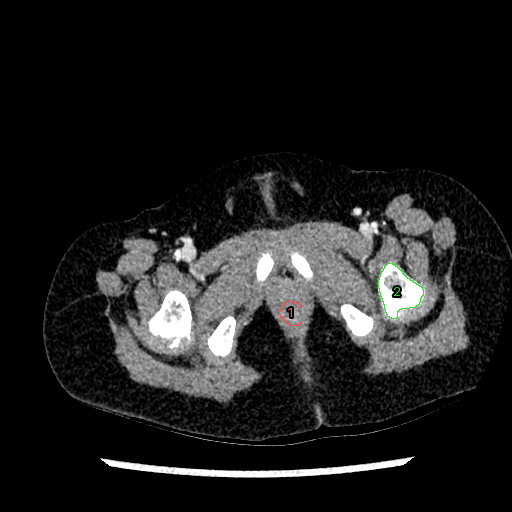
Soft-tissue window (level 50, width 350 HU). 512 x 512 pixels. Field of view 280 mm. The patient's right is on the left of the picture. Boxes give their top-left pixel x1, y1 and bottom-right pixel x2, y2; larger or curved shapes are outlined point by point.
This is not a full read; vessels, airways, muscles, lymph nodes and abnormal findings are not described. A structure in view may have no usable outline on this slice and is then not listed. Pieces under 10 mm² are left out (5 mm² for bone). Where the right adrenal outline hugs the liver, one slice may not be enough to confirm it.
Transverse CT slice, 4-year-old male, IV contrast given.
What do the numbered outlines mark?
1: rectum
2: left proximal femur
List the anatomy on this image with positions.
[{"structure": "right proximal femur", "location": ["x1=149 y1=291 x2=190 y2=350"], "area": "4.9 cm²"},
{"structure": "rectum", "location": ["x1=279 y1=301 x2=301 y2=325"], "area": "1.4 cm²"},
{"structure": "left proximal femur", "location": ["x1=378 y1=262 x2=423 y2=318"], "area": "4.9 cm²"},
{"structure": "other bones", "location": ["x1=207 y1=316 x2=235 y2=356", "x1=256 y1=254 x2=273 y2=280", "x1=292 y1=253 x2=312 y2=278", "outline [344, 304, 349, 304, 353, 306, 373, 320, 372, 328, 365, 335, 356, 335, 349, 328, 340, 309]"]},
{"structure": "skin surface", "location": ["outline [278, 152, 304, 154, 363, 170, 416, 168, 438, 172, 465, 186, 484, 205, 510, 241, 510, 298, 493, 349, 477, 381, 462, 393, 380, 423, 319, 429, 262, 441, 177, 431, 96, 409, 70, 396, 50, 366, 43, 338, 48, 291, 69, 246, 90, 228, 151, 208, 230, 162]"]}]